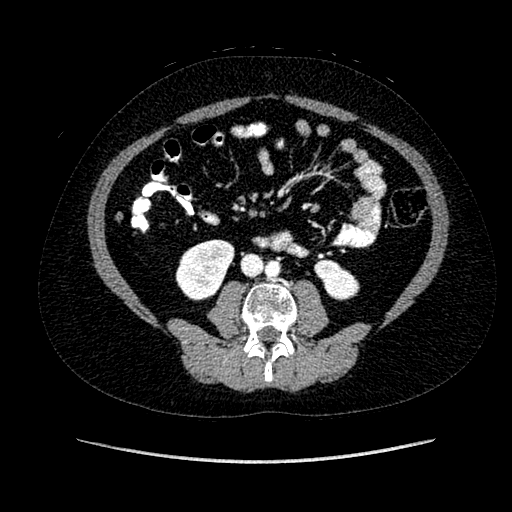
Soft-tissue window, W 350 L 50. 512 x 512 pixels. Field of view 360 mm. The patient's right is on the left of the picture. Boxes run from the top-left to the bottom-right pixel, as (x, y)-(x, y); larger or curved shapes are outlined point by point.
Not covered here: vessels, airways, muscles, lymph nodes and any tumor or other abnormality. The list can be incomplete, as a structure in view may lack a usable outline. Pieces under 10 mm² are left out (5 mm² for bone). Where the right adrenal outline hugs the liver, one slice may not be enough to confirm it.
CT, axial slice, 13 y, male, IV and oral contrast given.
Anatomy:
Large intestine: (112, 211)-(125, 223); (389, 186)-(429, 229)
Small intestine: outline (168, 135) (176, 136) (182, 141) (183, 153) (168, 162) (167, 168) (159, 180) (167, 184) (188, 182) (192, 187) (195, 202) (202, 208) (214, 211) (221, 218) (221, 223) (218, 226) (206, 225) (175, 198) (166, 193) (159, 193) (149, 200) (152, 205) (148, 216) (151, 231) (147, 236) (139, 238) (130, 221) (130, 207) (138, 197) (142, 185) (150, 177) (147, 171) (149, 162) (153, 158) (164, 154) (161, 143) (163, 138); (188, 123)-(225, 149); (226, 119)-(270, 139); (258, 149)-(273, 175); (268, 228)-(310, 258); (271, 133)-(288, 156); (291, 116)-(309, 132); (314, 122)-(331, 138); outline (347, 137) (357, 138) (360, 148) (370, 151) (372, 158) (381, 164) (386, 172) (386, 185) (379, 198) (379, 229) (373, 240) (365, 247) (339, 246) (336, 244) (338, 234) (347, 219) (347, 210) (364, 188) (355, 172) (357, 162) (342, 151) (342, 142)
Right kidney: outline (212, 239) (221, 239) (231, 243) (234, 247) (233, 258) (224, 273) (218, 289) (213, 294) (203, 299) (190, 298) (183, 292) (176, 281) (176, 272) (180, 258) (192, 246)
Duodenum: (252, 236)-(269, 247)
Left kidney: (314, 259)-(358, 300)
Bones: outline (265, 284) (273, 284) (285, 288) (292, 298) (296, 310) (295, 319) (285, 331) (293, 351) (287, 355) (279, 355) (274, 359) (272, 359) (273, 348) (281, 342) (279, 339) (282, 331) (273, 325) (264, 325) (256, 331) (258, 349) (263, 352) (262, 356) (248, 356) (248, 353) (244, 350) (250, 336) (250, 328) (242, 317) (244, 303) (254, 287); (264, 363)-(272, 381)
Skin surface: outline (224, 55) (320, 57) (365, 72) (390, 86) (421, 115) (460, 168) (487, 229) (497, 287) (493, 316) (483, 342) (470, 361) (440, 386) (398, 405) (357, 415) (306, 417) (262, 413) (189, 419) (156, 413) (105, 395) (77, 376) (55, 351) (40, 315) (38, 272) (52, 216) (75, 166) (101, 128) (140, 91) (177, 68)